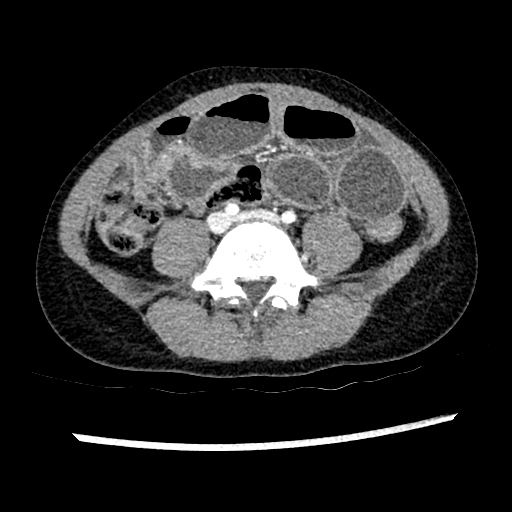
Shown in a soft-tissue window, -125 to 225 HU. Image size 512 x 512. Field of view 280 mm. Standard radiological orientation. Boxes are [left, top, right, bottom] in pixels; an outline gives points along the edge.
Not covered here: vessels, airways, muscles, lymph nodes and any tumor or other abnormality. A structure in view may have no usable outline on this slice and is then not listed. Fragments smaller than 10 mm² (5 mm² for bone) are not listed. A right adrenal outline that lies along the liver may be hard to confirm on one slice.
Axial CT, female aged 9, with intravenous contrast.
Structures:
Large intestine: outline 110,187 121,187 137,198 157,204 163,213 161,222 144,235 142,245 129,255 107,247 95,225 94,218 99,198 102,192; outline 250,162 257,162 263,165 263,179 271,195 270,198 256,207 244,207 235,202 226,202 216,211 206,210 204,208 204,201 207,196 229,180 240,166; [365, 215, 404, 242]
Small intestine: outline 245,92 259,92 349,117 359,129 361,142 383,148 395,160 405,186 402,206 387,217 367,221 344,211 335,197 315,210 300,209 280,201 266,183 265,168 271,159 289,147 273,137 244,157 231,175 204,197 204,213 201,215 141,197 122,184 105,185 122,156 162,120 199,112
Bones: outline 241,224 270,224 289,239 303,269 316,281 313,285 300,288 294,305 277,307 272,303 272,297 267,294 275,283 273,276 255,279 237,277 235,283 243,291 243,296 215,298 207,290 193,287 194,279 205,271 222,239
Skin surface: outline 220,66 300,67 342,78 385,107 442,163 461,195 471,223 477,271 465,310 439,340 418,353 390,362 341,366 290,377 224,378 105,366 79,354 57,335 40,305 35,268 46,216 62,182 101,138 154,93 186,74